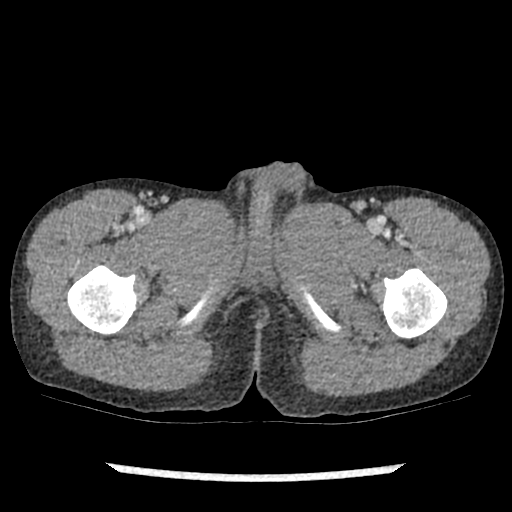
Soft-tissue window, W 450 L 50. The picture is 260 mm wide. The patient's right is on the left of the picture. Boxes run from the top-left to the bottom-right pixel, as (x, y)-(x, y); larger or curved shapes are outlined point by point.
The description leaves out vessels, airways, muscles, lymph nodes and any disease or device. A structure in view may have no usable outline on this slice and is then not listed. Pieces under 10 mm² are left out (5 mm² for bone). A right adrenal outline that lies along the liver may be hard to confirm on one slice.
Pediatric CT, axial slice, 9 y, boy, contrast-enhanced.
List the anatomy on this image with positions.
Right proximal femur: outline (99, 266) (107, 268) (120, 277) (131, 275) (135, 277) (133, 284) (135, 307) (125, 323) (111, 333) (102, 333) (84, 324) (72, 312) (68, 302) (68, 293) (71, 287)
Left proximal femur: outline (411, 269) (421, 271) (442, 292) (446, 306) (442, 315) (430, 328) (414, 336) (403, 337) (390, 327) (384, 312) (385, 279) (397, 280)
Other bones: outline (203, 298) (205, 300) (196, 316) (189, 322) (183, 323) (183, 318); outline (305, 293) (309, 294) (327, 316) (339, 326) (339, 328) (336, 331) (327, 329) (316, 317) (308, 303)
Outer skin contour: outline (271, 162) (296, 164) (333, 190) (407, 186) (435, 192) (464, 205) (485, 224) (501, 259) (504, 298) (489, 355) (471, 380) (443, 397) (399, 409) (351, 416) (298, 418) (281, 413) (254, 394) (214, 411) (141, 413) (56, 389) (31, 374) (12, 330) (10, 282) (20, 239) (31, 219) (47, 202) (77, 186) (114, 178) (142, 178) (192, 188) (215, 188) (244, 170)